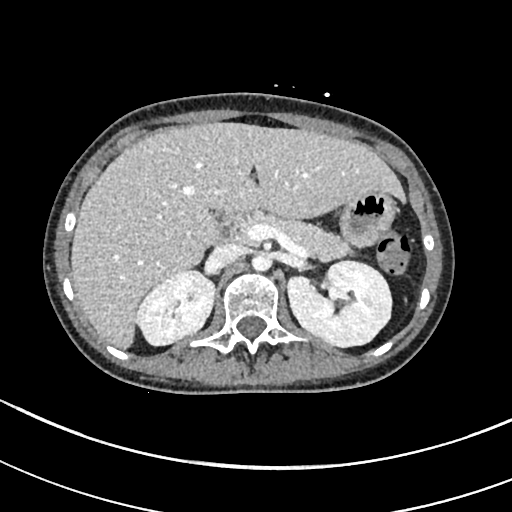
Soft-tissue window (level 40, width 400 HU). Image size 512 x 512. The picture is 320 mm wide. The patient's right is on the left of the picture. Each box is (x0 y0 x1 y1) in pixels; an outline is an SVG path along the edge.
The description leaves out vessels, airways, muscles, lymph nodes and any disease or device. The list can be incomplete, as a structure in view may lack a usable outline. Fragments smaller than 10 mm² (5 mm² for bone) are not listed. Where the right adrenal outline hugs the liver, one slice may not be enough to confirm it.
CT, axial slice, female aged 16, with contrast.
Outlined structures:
[{"structure": "spinal canal", "location": ["(238 316 265 337)"]},
{"structure": "liver", "location": ["outline M212 123L307 130L360 145L376 154L390 168L401 185L405 201L374 189L358 193L333 209L306 218L266 211L215 212L211 240L201 259L195 265L160 280L144 293L134 313L133 338L126 348H117L91 325L74 286L71 248L82 202L105 168L143 139L166 130Z"]},
{"structure": "stomach", "location": ["(339 192 395 247)"]},
{"structure": "pancreas", "location": ["outline M256 215H270L317 226L343 240L353 253L327 261L315 259L282 231L265 223H255L247 232L252 239L259 241L260 244L258 246L253 247L240 243L238 236L243 220Z"]},
{"structure": "duodenum", "location": ["(212 218 240 245)"]},
{"structure": "large intestine", "location": ["(375 228 411 275)"]},
{"structure": "right kidney", "location": ["outline M186 270H196L214 284L211 310L202 326L194 333L173 343L153 345L145 339L136 322L138 307L155 285Z"]},
{"structure": "left kidney", "location": ["outline M343 260L358 261L379 272L391 296L388 322L366 343L348 347L332 345L303 328L292 311L287 294L288 280L292 276H303L327 298L329 291L322 286V280L333 264Z"]},
{"structure": "bones", "location": ["(64 279 73 299)", "(65 214 75 230)", "(107 346 127 359)", "outline M247 274L263 276L273 284L277 291V322L286 332L302 339L279 341L275 344L260 341L253 353L243 340L236 342L227 352L208 345H190L191 342L209 337L223 328L226 319L224 306L226 289L236 279Z with a hole M254 315L263 318L267 326L251 343L236 329V324L242 317Z", "(373 342 391 355)", "(420 289 429 308)", "(424 235 433 250)"]},
{"structure": "skin surface", "location": ["outline M222 92L280 94L364 116L396 134L413 151L433 181L445 208L453 239V282L443 314L429 338L390 375L359 387L318 393H169L139 387L109 375L76 346L62 326L46 288L42 250L54 200L70 169L86 149L125 114L163 100Z"]}]